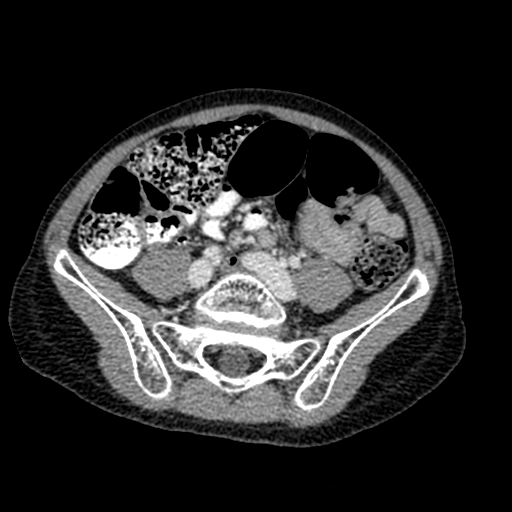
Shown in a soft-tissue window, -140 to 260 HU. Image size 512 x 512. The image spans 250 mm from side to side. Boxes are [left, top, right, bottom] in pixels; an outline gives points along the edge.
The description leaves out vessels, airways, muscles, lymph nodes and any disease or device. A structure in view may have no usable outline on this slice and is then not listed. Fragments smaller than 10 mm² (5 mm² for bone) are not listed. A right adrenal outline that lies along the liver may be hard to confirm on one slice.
Axial CT, girl, 7 years old, IV and oral contrast given.
Structures:
The large intestine is at outline 237,114 278,117 348,138 377,161 379,183 368,192 343,195 332,205 306,197 291,214 282,212 271,194 253,197 223,190 216,193 176,237 143,244 133,260 123,267 104,267 82,251 77,240 78,222 103,179 130,150 166,128; outline 378,236 391,238 406,244 410,251 409,263 386,284 371,291 363,291 351,275 350,262 361,246 368,240. Small intestine: outline 226,193 247,201 267,198 273,210 288,221 309,203 328,208 346,200 370,197 398,214 404,222 404,229 399,234 358,235 351,255 342,262 323,259 307,251 285,253 270,247 248,245 220,259 203,278 195,281 190,278 189,270 207,244 199,227 201,219 213,202. Bones at outline 63,250 99,293 139,318 170,379 167,394 162,397 154,397 142,389 134,374 126,340 112,317 82,287 56,270 54,266 56,258; outline 160,319 186,328 205,327 266,337 286,344 315,338 319,347 304,367 291,377 273,377 231,392 200,373 185,369 174,362 154,333 154,326 with a hole 219,342 255,347 266,355 266,362 261,369 244,378 223,376 202,357 206,345; outline 234,274 247,274 263,287 283,311 284,317 280,323 256,327 242,321 225,319 217,321 197,307 197,302 209,290 223,279; outline 414,270 419,271 427,280 427,291 375,324 347,354 324,400 310,409 301,407 295,400 296,393 308,373 322,358 330,340 335,335 350,330 376,315. Skin surface at outline 229,88 296,92 322,100 355,118 390,146 411,169 439,212 451,243 465,326 465,346 458,363 436,388 400,414 326,445 299,448 244,443 168,431 119,417 86,402 33,370 22,357 12,332 9,319 12,285 44,213 67,180 101,146 136,121 187,98.